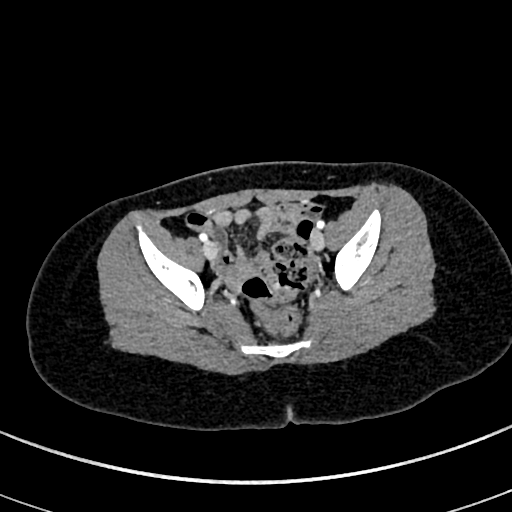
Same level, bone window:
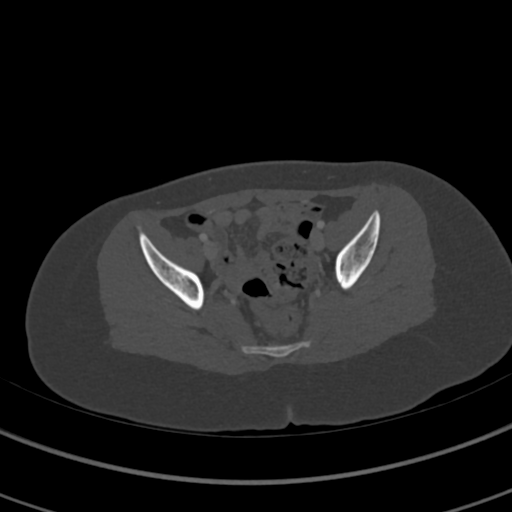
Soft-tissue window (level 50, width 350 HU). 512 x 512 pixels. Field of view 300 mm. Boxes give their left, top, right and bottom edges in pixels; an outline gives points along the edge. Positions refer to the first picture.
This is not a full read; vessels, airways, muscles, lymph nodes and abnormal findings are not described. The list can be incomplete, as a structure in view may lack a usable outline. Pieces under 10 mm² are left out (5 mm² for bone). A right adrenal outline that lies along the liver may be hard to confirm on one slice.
Pediatric CT, axial slice, 6 y, female, with contrast.
Outlined structures:
- Small intestine: outline (300, 202) (297, 219) (290, 232) (273, 231) (265, 235) (262, 246) (270, 257) (241, 282) (238, 295) (227, 289) (216, 272) (218, 245) (215, 240) (204, 232) (188, 227) (184, 221) (184, 215) (191, 211) (211, 217) (224, 210) (235, 213) (246, 208) (254, 212) (263, 206) with a hole (254, 215) (260, 219) (256, 235) (258, 252) (250, 258) (247, 257) (241, 245) (237, 244) (234, 256) (227, 248) (225, 227) (233, 220) (239, 225) (242, 224)
- Large intestine: outline (307, 202) (324, 207) (308, 237) (314, 262) (313, 276) (294, 302) (303, 317) (298, 330) (290, 337) (275, 338) (263, 330) (240, 287) (272, 258) (271, 245) (295, 229) (301, 206)
- Bones: outline (138, 226) (156, 248) (168, 259) (191, 270) (197, 275) (204, 291) (203, 304) (198, 310) (192, 309) (184, 303) (166, 287) (151, 270) (139, 244) (140, 231); outline (307, 341) (309, 342) (309, 345) (307, 347) (302, 346) (284, 356) (277, 357) (267, 353) (245, 353) (242, 350) (243, 346) (287, 346); outline (375, 210) (377, 210) (380, 215) (380, 228) (373, 255) (355, 283) (350, 288) (343, 289) (335, 276) (336, 256) (359, 231)
- Skin surface: outline (275, 160) (395, 162) (424, 170) (457, 190) (482, 215) (510, 255) (510, 351) (475, 377) (394, 415) (343, 425) (293, 425) (264, 431) (186, 431) (147, 425) (76, 405) (46, 384) (37, 373) (28, 350) (28, 299) (45, 257) (73, 224) (112, 200) (190, 174) (234, 164)